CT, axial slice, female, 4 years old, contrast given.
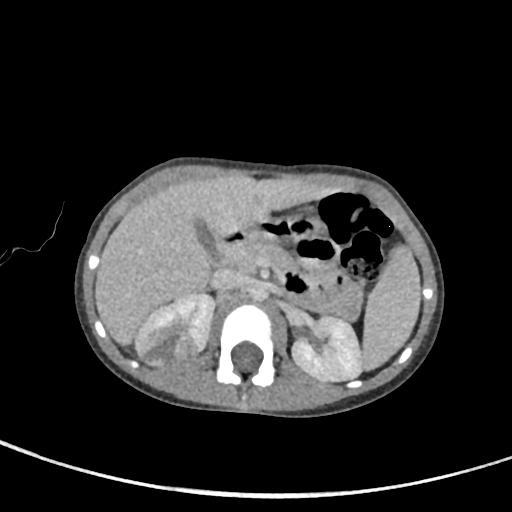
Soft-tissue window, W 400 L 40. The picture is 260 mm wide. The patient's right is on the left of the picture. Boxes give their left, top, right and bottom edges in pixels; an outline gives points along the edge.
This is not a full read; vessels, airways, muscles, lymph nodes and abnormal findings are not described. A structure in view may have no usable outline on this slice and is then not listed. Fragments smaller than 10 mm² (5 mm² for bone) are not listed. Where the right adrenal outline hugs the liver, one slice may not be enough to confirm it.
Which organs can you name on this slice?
Liver, right kidney, gallbladder, duodenum, pancreas, spinal canal, stomach, small intestine, left kidney, large intestine and spleen.
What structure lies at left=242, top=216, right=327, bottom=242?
Stomach.
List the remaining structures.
Liver: outline (226, 177) (255, 181) (287, 180) (335, 189) (323, 196) (274, 210) (221, 237) (214, 233) (204, 218) (195, 217) (193, 233) (208, 261) (205, 286) (175, 295) (153, 308) (138, 324) (131, 342) (120, 344) (100, 316) (95, 293) (100, 261) (111, 235) (137, 205) (152, 195) (186, 182)
Right kidney: outline (192, 293) (207, 294) (214, 300) (205, 346) (183, 365) (163, 367) (148, 365) (139, 357) (135, 348) (135, 337) (141, 325) (160, 306) (171, 304) (177, 297)
Gallbladder: outline (197, 218) (200, 218) (205, 221) (210, 229) (215, 245) (221, 251) (221, 256) (219, 259) (213, 258) (200, 244) (195, 233) (195, 220)
Duodenum: left=210, top=261, right=221, bottom=269; left=216, top=229, right=245, bottom=249
Pancreas: left=222, top=242, right=298, bottom=271
Spinal canal: left=231, top=342, right=261, bottom=372
Small intestine: outline (307, 237) (328, 238) (338, 249) (338, 261) (343, 269) (362, 283) (363, 300) (356, 321) (351, 322) (330, 313) (312, 313) (284, 298) (278, 285) (278, 273) (297, 272) (300, 267) (280, 244)
Left kidney: outline (324, 316) (338, 317) (351, 326) (361, 353) (362, 368) (358, 376) (342, 381) (325, 381) (310, 376) (294, 362) (291, 346) (300, 337) (307, 339) (309, 346) (316, 354) (320, 356) (324, 353) (324, 346) (330, 338) (326, 335) (319, 335) (315, 329) (316, 320)
Large intestine: outline (336, 192) (359, 192) (365, 195) (388, 216) (394, 226) (385, 262) (377, 280) (368, 291) (364, 289) (365, 283) (352, 276) (342, 265) (340, 248) (331, 239) (328, 226) (318, 215) (317, 208) (310, 204) (311, 201)
Spleen: outline (397, 244) (410, 250) (419, 275) (417, 316) (408, 337) (395, 352) (381, 364) (367, 370) (364, 366) (363, 336) (368, 296) (378, 283)
Bones: left=89, top=256, right=98, bottom=268; left=95, top=322, right=105, bottom=336; left=132, top=362, right=137, bottom=367; outline (244, 305) (251, 305) (261, 310) (269, 321) (273, 377) (271, 383) (265, 386) (257, 385) (252, 381) (252, 378) (259, 371) (264, 353) (257, 344) (248, 339) (238, 342) (230, 350) (232, 372) (240, 379) (239, 383) (225, 383) (217, 378) (220, 367) (221, 336) (224, 322) (234, 310); left=348, top=381, right=360, bottom=387; left=399, top=348, right=411, bottom=362; left=423, top=289, right=431, bottom=298
Skin surface: outline (193, 156) (277, 164) (342, 165) (374, 174) (395, 189) (428, 234) (443, 278) (443, 309) (437, 334) (424, 360) (403, 383) (374, 401) (346, 411) (314, 417) (281, 417) (194, 409) (167, 403) (132, 387) (99, 359) (80, 324) (74, 295) (76, 266) (88, 231) (106, 203) (138, 175) (167, 160)